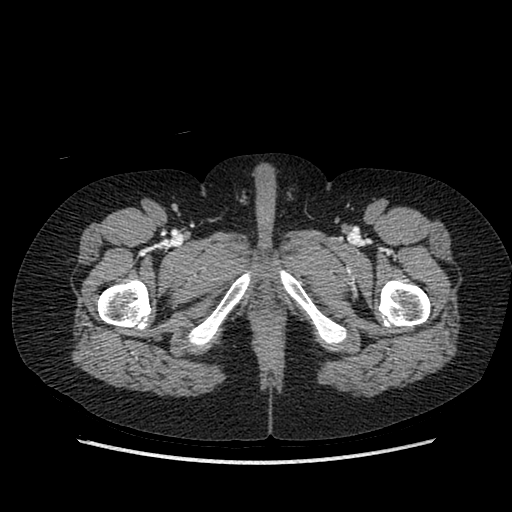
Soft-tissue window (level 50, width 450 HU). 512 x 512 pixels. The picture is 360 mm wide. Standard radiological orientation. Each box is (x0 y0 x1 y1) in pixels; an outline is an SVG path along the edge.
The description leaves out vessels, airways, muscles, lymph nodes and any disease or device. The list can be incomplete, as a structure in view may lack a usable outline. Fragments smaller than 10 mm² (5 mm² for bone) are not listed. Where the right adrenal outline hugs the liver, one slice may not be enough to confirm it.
CT, axial slice, 13-year-old male, with intravenous and oral contrast.
Structures:
| Organ or tissue | Where |
|---|---|
| Upper right femur | outline M135 280L143 283L147 289L150 308L147 325L143 328L129 327L109 323L102 319L98 311V299L100 295L112 286L126 284Z; area 10.0 cm² |
| Upper left femur | outline M391 280L415 286L424 292L429 300V314L424 321L408 325H387L383 322L379 308L381 291Z; area 9.4 cm² |
| Remaining bones | outline M245 274L248 276L249 282L242 296L225 315L215 333L204 343H195L191 341V332L211 315L223 300L232 285Z; outline M282 272L287 273L298 281L301 288L315 307L324 316L338 324L345 330V336L340 341L328 342L321 337L309 314L286 290L281 278Z |
| Body surface (skin) | outline M265 153L298 156L329 176L359 168L400 170L429 176L459 192L486 218L510 254V295L487 363L468 389L427 413L362 435L317 441L270 437L256 441L209 442L153 435L106 421L49 387L32 371L22 358L12 329L14 285L32 241L67 198L84 186L108 176L167 169L199 177L229 158Z |